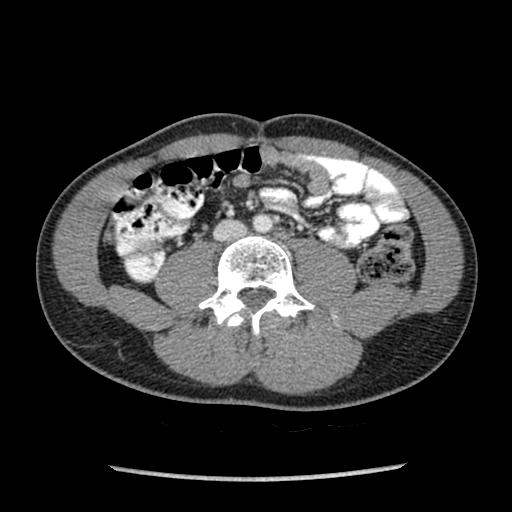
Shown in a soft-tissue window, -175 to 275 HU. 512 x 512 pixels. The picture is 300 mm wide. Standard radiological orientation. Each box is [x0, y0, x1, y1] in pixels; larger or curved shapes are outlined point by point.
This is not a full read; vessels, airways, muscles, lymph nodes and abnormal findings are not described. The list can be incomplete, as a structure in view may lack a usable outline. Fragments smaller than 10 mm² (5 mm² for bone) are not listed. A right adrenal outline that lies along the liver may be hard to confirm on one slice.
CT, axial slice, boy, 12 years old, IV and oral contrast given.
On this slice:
- Large bowel: outline 169,161 180,162 193,173 203,192 203,203 191,218 189,229 163,243 165,254 155,280 138,284 125,271 114,247 103,242 104,230 113,205 131,181 144,170 155,173 160,165; outline 391,224 405,224 412,229 411,253 415,262 414,276 404,284 365,282 356,273 358,260 361,255 378,244 381,232
- Small bowel: outline 253,144 272,144 295,152 361,162 378,171 396,187 410,217 405,221 381,223 357,246 338,248 321,239 317,232 334,224 337,206 362,201 363,196 335,195 318,208 299,204 303,217 314,226 307,229 290,215 266,209 258,194 260,187 282,186 292,190 297,199 303,201 310,196 307,188 310,181 303,174 282,165 275,169 268,165 252,176 249,187 241,188 231,184 239,173 235,171 226,176 219,190 214,191 204,188 193,170 180,160
- Bone: outline 249,236 264,238 282,247 287,255 288,253 293,285 313,305 311,309 298,310 294,316 282,316 275,309 265,311 259,318 257,334 253,330 252,315 277,293 265,285 246,286 237,292 236,297 244,305 234,313 243,319 238,325 227,324 232,313 218,323 212,307 199,307 201,302 218,290 218,265 224,251 234,242
- Body surface (skin): outline 219,112 258,119 302,113 343,122 408,159 448,194 463,215 473,238 477,284 464,332 448,357 434,371 401,391 367,403 325,411 286,411 253,405 179,401 145,393 94,371 61,343 44,315 36,283 38,239 56,199 81,173 110,154 185,118